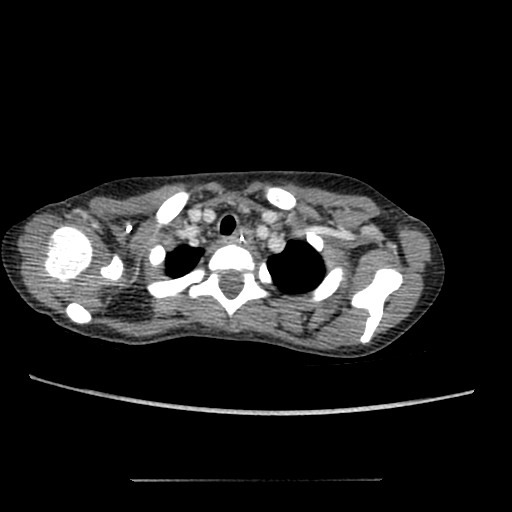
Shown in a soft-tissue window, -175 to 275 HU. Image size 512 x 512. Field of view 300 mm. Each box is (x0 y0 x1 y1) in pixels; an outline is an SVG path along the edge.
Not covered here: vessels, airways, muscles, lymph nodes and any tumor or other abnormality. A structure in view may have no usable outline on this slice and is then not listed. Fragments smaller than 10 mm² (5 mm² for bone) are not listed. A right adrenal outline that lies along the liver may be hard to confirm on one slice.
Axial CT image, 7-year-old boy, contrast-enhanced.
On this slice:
| Structure | Location |
|---|---|
| Vertebral canal | (218 271 243 296) |
| Right lung | (166 245 202 277) |
| Left lung | (268 240 324 293) |
| Esophagus | (223 226 252 244) |
| Bone | (44 226 92 281); (66 303 90 322); (100 256 122 280); outline M196 270L203 271V276L201 279L197 282L187 285L175 295L159 298L153 295L148 289V287L154 282L174 280L181 278Z; (149 245 165 265); (157 192 187 223); outline M213 273L217 274L218 287L224 296L229 300L234 299L243 289L244 274L246 273H251L253 275L254 281L266 294L262 297L247 300L231 314L212 295L205 294L192 297L189 294L191 287L204 282Z; (209 245 253 270); (259 263 270 282); (267 188 295 209); (306 233 323 250); outline M335 268H340L342 271V278L338 286L327 297L320 300H315L314 292L327 275Z; outline M382 268L395 270L401 275L402 281L398 288L385 298L383 302L382 316L370 338L366 342H363L360 338L365 330V323L369 317V312L365 308L354 306L352 304V298L355 294L367 287L374 279L376 272Z |
| Body surface (skin) | outline M256 170H305L349 176L369 185L421 221L434 236L443 259V280L430 306L390 344L362 357L327 358L268 343L210 337H182L145 345H124L80 337L64 330L32 308L1 268V236L11 227L48 204L100 184L138 176Z |